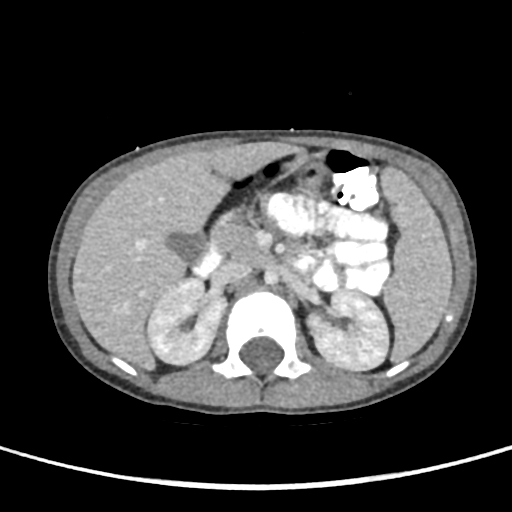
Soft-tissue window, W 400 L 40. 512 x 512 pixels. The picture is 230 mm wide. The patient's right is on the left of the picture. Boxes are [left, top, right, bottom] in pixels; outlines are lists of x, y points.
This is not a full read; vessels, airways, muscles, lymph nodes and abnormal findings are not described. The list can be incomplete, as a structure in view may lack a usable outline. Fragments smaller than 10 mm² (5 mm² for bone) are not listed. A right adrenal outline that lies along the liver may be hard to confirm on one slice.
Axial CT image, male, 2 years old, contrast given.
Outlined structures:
The liver is at outline 257,142 284,143 303,148 272,159 240,178 227,177 228,189 201,226 169,228 159,237 159,245 186,269 162,293 147,315 144,335 154,359 153,367 147,369 136,365 101,345 82,318 73,283 80,237 99,204 125,178 162,160 201,150. The right kidney is at outline 184,278 199,279 203,284 205,298 222,296 227,304 207,351 191,363 178,365 167,363 154,353 148,341 147,330 152,311 159,300 169,288. Gallbladder at [161, 229, 206, 265]. The duodenum is at outline 231,210 235,210 235,217 231,221 219,225 214,232 214,242 223,252 223,259 208,277 202,278 197,275 192,268 202,257 208,245 210,233 216,220 226,212. The pancreas is at [216, 223, 271, 263]. Large intestine: outline 275,161 280,162 281,167 279,171 272,177 259,181 243,190 235,190 232,187 232,181 240,180 249,174 255,174 269,163; outline 336,148 349,150 370,158 376,163 379,200 372,206 365,209 355,209 349,205 341,204 330,194 332,179 323,161 323,153 328,149. Spinal canal at [242, 338, 281, 370]. The small intestine is at outline 272,191 311,196 348,210 384,217 389,227 385,243 390,272 381,293 371,296 352,288 325,291 317,287 309,276 300,276 292,271 282,260 286,249 285,237 269,229 262,219 260,199. Stomach: [297, 162, 325, 189]. Left kidney: outline 338,290 352,290 365,295 375,304 385,320 388,332 387,352 382,362 370,369 350,370 334,365 326,360 316,347 307,324 307,317 311,312 320,314 332,325 343,330 351,321 348,317 336,313 330,305 331,295. The spleen is at outline 384,166 403,172 432,207 441,226 451,268 449,296 437,326 417,350 397,362 390,360 395,329 384,301 384,289 394,270 394,249 400,232 390,215 380,182. Bones at [113, 358, 135, 374]; outline 266,293 281,298 288,305 294,322 296,356 300,362 310,367 309,370 294,378 275,373 274,370 284,358 284,349 272,337 258,335 243,343 237,353 251,373 227,377 215,371 213,366 223,363 229,354 226,331 234,305 242,298; [387, 362, 407, 376]. The skin surface is at outline 242,129 323,129 374,136 421,152 447,174 469,219 475,247 476,282 465,330 453,351 432,374 393,397 348,411 316,415 212,415 134,398 93,375 71,354 58,333 51,312 48,261 60,217 78,187 107,162 141,146 186,134.